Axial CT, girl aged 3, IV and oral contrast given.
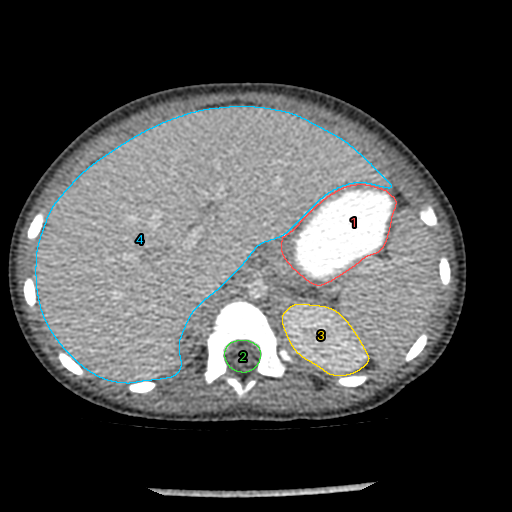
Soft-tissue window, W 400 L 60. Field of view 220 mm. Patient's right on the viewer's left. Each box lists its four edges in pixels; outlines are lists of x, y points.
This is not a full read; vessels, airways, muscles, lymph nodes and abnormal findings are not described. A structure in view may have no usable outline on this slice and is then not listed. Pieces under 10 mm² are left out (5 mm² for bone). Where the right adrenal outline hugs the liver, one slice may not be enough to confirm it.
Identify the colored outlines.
1: stomach
2: vertebral canal
3: left kidney
4: liver
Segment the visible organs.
Liver: outline (229, 106) (264, 107) (300, 116) (347, 142) (391, 187) (365, 182) (338, 187) (321, 198) (286, 233) (258, 245) (190, 315) (179, 340) (181, 366) (175, 375) (129, 383) (99, 377) (62, 347) (40, 309) (35, 266) (37, 246) (46, 218) (54, 203) (83, 171) (129, 139) (190, 112); area 98.7 cm²
Vertebral canal: outline (236, 340) (248, 340) (259, 347) (259, 362) (253, 369) (246, 372) (241, 372) (232, 369) (227, 364) (224, 357) (225, 348) (230, 342)
Stomach: outline (356, 184) (381, 188) (394, 197) (396, 204) (386, 241) (378, 252) (366, 256) (331, 281) (313, 284) (284, 258) (282, 237) (327, 196); area 14.0 cm²
Left kidney: outline (294, 304) (325, 306) (338, 312) (363, 345) (369, 358) (367, 363) (353, 373) (333, 375) (297, 353) (282, 324) (283, 313); area 7.9 cm²
Spleen: outline (406, 207) (417, 216) (431, 238) (437, 259) (437, 290) (429, 315) (410, 348) (394, 364) (382, 369) (353, 321) (340, 309) (339, 295) (347, 278) (358, 266) (372, 256) (388, 254) (393, 218); area 17.6 cm²
Bone: left=23, top=279, right=35, bottom=306; left=27, top=214, right=43, bottom=238; left=59, top=353, right=82, bottom=374; left=129, top=381, right=154, bottom=392; outline (238, 301) (251, 304) (265, 317) (276, 339) (276, 355) (284, 370) (280, 376) (260, 373) (257, 369) (261, 357) (259, 346) (250, 339) (235, 339) (223, 349) (226, 365) (224, 373) (209, 383) (205, 376) (209, 356) (208, 338) (215, 331) (216, 319) (221, 310) (228, 304); left=227, top=378, right=255, bottom=395; left=338, top=376, right=366, bottom=386; left=406, top=335, right=426, bottom=360; left=420, top=207, right=436, bottom=225; left=439, top=258, right=450, bottom=284
Body surface (skin): outline (218, 82) (300, 86) (329, 94) (359, 108) (410, 149) (433, 176) (453, 208) (463, 237) (466, 264) (465, 294) (455, 329) (442, 353) (426, 371) (371, 410) (335, 419) (287, 422) (172, 422) (130, 417) (93, 404) (62, 385) (42, 365) (21, 331) (9, 289) (10, 244) (21, 209) (43, 173) (78, 135) (116, 108) (161, 90)